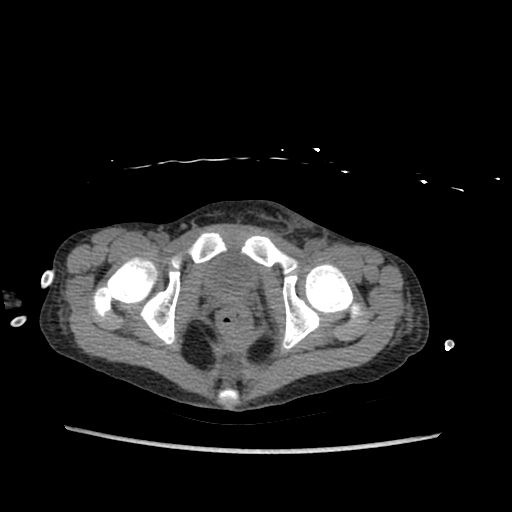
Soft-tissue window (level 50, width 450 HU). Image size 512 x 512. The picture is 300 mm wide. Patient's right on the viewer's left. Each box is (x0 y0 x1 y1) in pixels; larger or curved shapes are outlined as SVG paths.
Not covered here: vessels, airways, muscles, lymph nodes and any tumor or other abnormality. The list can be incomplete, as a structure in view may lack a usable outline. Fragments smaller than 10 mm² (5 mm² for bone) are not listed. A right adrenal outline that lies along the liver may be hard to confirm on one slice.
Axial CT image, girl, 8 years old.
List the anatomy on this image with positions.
[{"structure": "bladder", "location": ["(205 250 258 296)"]},
{"structure": "rectum", "location": ["(214 303 255 342)"]},
{"structure": "upper right femur", "location": ["outline M134 258L147 260L152 264L155 270L154 282L149 293L143 299L132 303L123 302L113 297L110 300L109 310L105 314H102L94 306L95 293L108 283L109 279L120 267Z"]},
{"structure": "upper left femur", "location": ["(305 264 361 318)"]},
{"structure": "remaining bones", "location": ["outline M171 271L179 272V291L174 309L173 332L175 338L170 343H166L148 325L141 315V312L144 306L152 298L168 287Z", "(172 256 180 265)", "(190 233 225 262)", "(220 390 235 397)", "outline M252 236L266 237L281 253L291 258L295 262L296 266L291 271L285 273V269L279 261L274 262L270 266H266L253 259L242 251V248L245 245L246 241Z", "outline M290 275L296 276L294 284L296 296L317 314L319 320L318 325L313 330L291 347L287 348L284 346L286 310L283 289L284 279Z"]},
{"structure": "body surface (skin)", "location": ["outline M226 200L274 202L342 236L400 258L413 271L425 299L429 318L425 342L396 369L372 381L344 385L250 411H221L178 403L91 369L59 353L48 342L42 332L38 312L52 287L56 253L72 235L122 222H170L203 206Z"]}]